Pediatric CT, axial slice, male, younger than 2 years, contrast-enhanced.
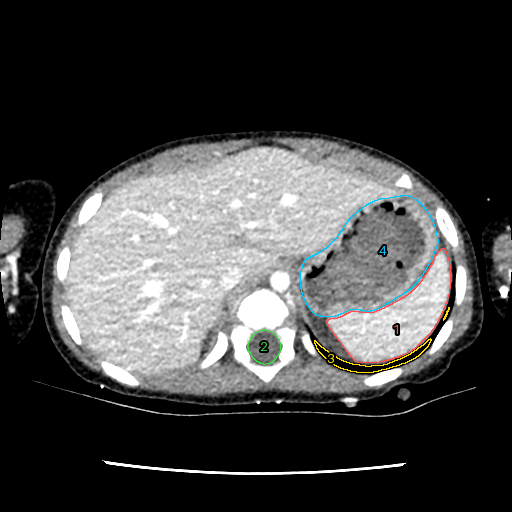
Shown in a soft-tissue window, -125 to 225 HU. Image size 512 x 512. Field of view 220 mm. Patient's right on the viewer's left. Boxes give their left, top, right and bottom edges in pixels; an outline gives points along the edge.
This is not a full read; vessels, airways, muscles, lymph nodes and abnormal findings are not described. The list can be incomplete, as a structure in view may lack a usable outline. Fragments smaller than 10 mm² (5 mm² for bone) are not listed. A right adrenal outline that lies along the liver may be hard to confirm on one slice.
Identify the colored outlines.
1: spleen
2: spinal canal
3: left lung
4: stomach
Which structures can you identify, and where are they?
| Organ or tissue | Where |
|---|---|
| Liver | outline (257, 146) (274, 146) (362, 172) (389, 182) (400, 192) (377, 197) (362, 205) (321, 248) (309, 253) (281, 255) (269, 267) (243, 280) (218, 305) (199, 347) (199, 358) (190, 367) (146, 377) (98, 356) (84, 338) (67, 294) (68, 268) (77, 232) (110, 194) (128, 180) (201, 164) |
| Right adrenal gland | left=213, top=304, right=222, bottom=326 |
| Spinal canal | left=247, top=329, right=280, bottom=364 |
| Stomach | outline (400, 195) (411, 196) (420, 202) (435, 226) (438, 243) (421, 277) (406, 292) (374, 310) (350, 309) (335, 316) (313, 313) (300, 288) (304, 260) (325, 248) (363, 206) (380, 198) |
| Left lung | outline (430, 338) (431, 340) (428, 346) (415, 358) (405, 363) (373, 372) (356, 372) (340, 368) (329, 362) (318, 351) (314, 343) (315, 340) (326, 350) (344, 361) (353, 364) (370, 366) (382, 365) (399, 359) (415, 350) |
| Spleen | outline (441, 248) (445, 249) (449, 260) (450, 288) (443, 311) (431, 332) (414, 349) (398, 357) (379, 362) (355, 361) (326, 321) (350, 311) (373, 312) (403, 297) (420, 282) |
| Bones | left=57, top=249, right=69, bottom=278; left=62, top=307, right=80, bottom=342; left=79, top=194, right=101, bottom=223; left=103, top=362, right=136, bottom=385; outline (258, 291) (275, 295) (285, 305) (287, 313) (281, 326) (293, 332) (292, 358) (280, 367) (269, 380) (264, 380) (236, 358) (234, 346) (229, 341) (223, 354) (205, 366) (203, 362) (215, 346) (219, 335) (223, 334) (229, 338) (233, 330) (242, 323) (238, 316) (241, 302) with a hole (262, 327) (275, 328) (282, 343) (280, 360) (273, 366) (252, 364) (246, 349) (250, 333) (254, 329); left=303, top=337, right=312, bottom=351; left=366, top=369, right=399, bottom=385; left=398, top=176, right=410, bottom=187; left=432, top=322, right=451, bottom=350; left=436, top=209, right=457, bottom=245; left=456, top=268, right=465, bottom=301 |
| Skin surface | outline (248, 130) (303, 130) (365, 144) (393, 156) (424, 176) (471, 228) (477, 230) (500, 220) (510, 222) (510, 299) (489, 312) (474, 339) (436, 377) (426, 383) (403, 383) (385, 397) (362, 403) (349, 397) (336, 397) (319, 405) (200, 407) (128, 397) (83, 379) (40, 329) (20, 330) (12, 324) (1, 306) (4, 301) (0, 282) (0, 229) (4, 212) (1, 205) (15, 186) (37, 180) (61, 198) (69, 199) (114, 166) (165, 142) |